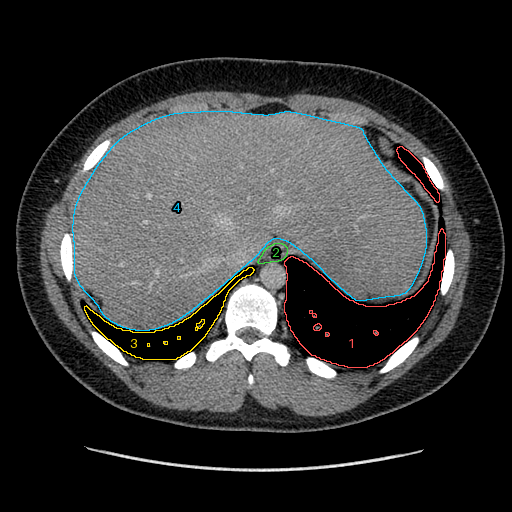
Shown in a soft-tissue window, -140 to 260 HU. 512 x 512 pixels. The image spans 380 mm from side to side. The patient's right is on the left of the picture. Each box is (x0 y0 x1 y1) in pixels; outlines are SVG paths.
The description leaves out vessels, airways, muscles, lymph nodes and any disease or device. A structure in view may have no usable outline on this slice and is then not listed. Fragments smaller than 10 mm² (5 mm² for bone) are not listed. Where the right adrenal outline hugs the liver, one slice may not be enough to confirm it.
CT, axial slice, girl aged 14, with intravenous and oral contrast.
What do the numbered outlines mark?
1: left lung
2: esophagus
3: right lung
4: liver
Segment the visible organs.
Liver: outline M200 111L264 115L290 111L361 128L382 164L423 213L426 248L410 288L400 295L355 300L299 249L285 240L274 238L223 285L172 323L155 329L135 330L106 318L74 274L72 224L78 197L98 163L124 135L162 116Z
Right lung: outline M248 267H252L253 272L240 279L228 291L217 318L205 336L190 351L176 359H142L123 351L92 324L84 310L86 305L105 321L123 330L133 332L161 330L189 317Z
Spinal canal: (240 327 258 343)
Esophagus: (257 243 287 263)
Left lung: outline M441 228L445 233V258L435 300L417 330L392 353L367 367H347L311 355L299 343L284 312L287 279L284 261L288 257L306 262L350 300L366 306H385L413 296L428 280Z; outline M399 146H402L408 150L422 164L429 179L439 193L438 202L434 200L415 175L400 160L396 151L397 147Z
Skeleton: (60 234 72 279); outline M106 140L109 143L101 157L92 167L84 169V164L88 156L96 147Z; outline M93 332L99 334L114 346L119 351L127 364H121L103 351L95 342L92 335Z; (175 353 195 368); outline M246 285L260 287L271 295L276 307L275 327L269 333H265L252 326H244L237 329L234 335L247 344L265 338L285 346L289 357L288 362L283 366L276 361L273 354L258 352L248 360L235 348L224 352L213 361L206 358L211 345L216 341L224 340L229 335L225 317L230 298L238 289Z; (248 375 253 383); outline M309 358H314L322 362L331 368L335 372V374L329 378L317 375L311 371L308 366L307 360Z; outline M414 338H417L418 341L410 354L395 367L388 371L382 372L381 370L387 364L394 353Z; outline M424 158L428 159L439 172L443 182V187L439 188L433 182L426 170L423 160Z; (441 251 454 293)
Outer skin contour: outline M220 57L324 62L379 72L429 99L452 122L469 146L489 184L499 213L505 254L503 277L493 314L478 346L457 373L431 394L371 419L321 431L276 433L187 427L141 417L102 400L70 375L40 338L24 304L16 267L18 209L39 158L78 112L116 83L163 64Z